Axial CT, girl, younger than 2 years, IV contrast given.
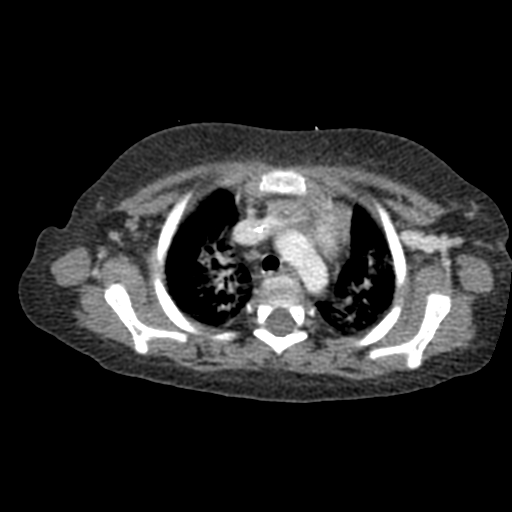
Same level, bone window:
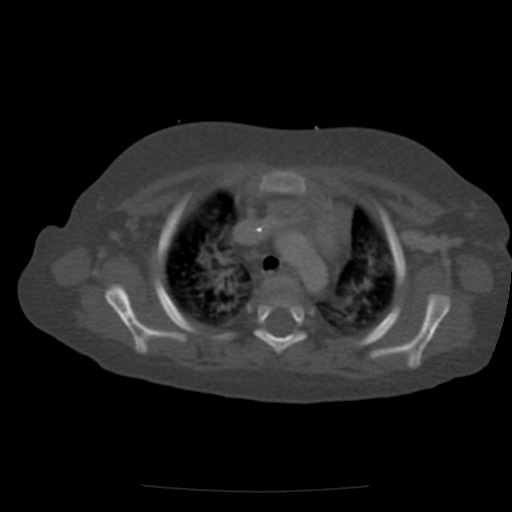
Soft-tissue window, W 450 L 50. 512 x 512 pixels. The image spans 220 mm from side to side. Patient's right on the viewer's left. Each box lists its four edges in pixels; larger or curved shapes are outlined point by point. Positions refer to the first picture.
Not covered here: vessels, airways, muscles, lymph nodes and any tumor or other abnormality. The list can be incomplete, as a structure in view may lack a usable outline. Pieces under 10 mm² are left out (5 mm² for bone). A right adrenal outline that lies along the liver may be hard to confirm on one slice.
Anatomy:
The right lung is at outline (219, 188) (232, 193) (238, 215) (229, 231) (227, 247) (217, 256) (221, 266) (215, 283) (219, 289) (234, 293) (240, 284) (235, 271) (242, 265) (249, 274) (250, 296) (237, 314) (213, 326) (194, 319) (177, 305) (167, 285) (165, 264) (180, 224) (204, 197). Esophagus at left=265, top=268, right=293, bottom=277. The thymus is at left=266, top=199, right=308, bottom=217. The spinal canal is at outline (277, 308) (286, 309) (293, 318) (291, 330) (288, 334) (284, 336) (277, 336) (272, 334) (268, 326) (268, 315) (271, 311). Left lung at outline (357, 206) (363, 206) (383, 232) (394, 274) (394, 292) (390, 305) (376, 322) (360, 331) (341, 334) (325, 323) (317, 304) (328, 293) (348, 253) (352, 217). The bones are at outline (113, 284) (119, 284) (124, 288) (129, 297) (131, 307) (137, 319) (141, 323) (154, 329) (174, 331) (184, 334) (185, 340) (180, 341) (170, 337) (151, 337) (146, 341) (147, 350) (145, 352) (138, 351) (135, 347) (132, 333) (106, 301) (104, 296) (105, 291); outline (156, 278) (159, 279) (177, 310) (193, 327) (195, 331) (188, 331) (182, 329) (168, 317) (159, 302) (155, 290) (154, 282); outline (186, 198) (184, 207) (175, 225) (175, 228) (169, 239) (168, 245) (160, 262) (157, 258) (157, 248) (163, 227) (172, 211) (178, 204); outline (260, 328) (263, 328) (271, 334) (279, 337) (283, 337) (295, 331) (305, 333) (306, 337) (286, 347) (278, 353) (271, 346) (254, 334) (254, 331); outline (279, 295) (288, 295) (295, 299) (295, 305) (301, 306) (303, 309) (303, 321) (300, 324) (297, 323) (290, 311) (286, 307) (281, 306) (275, 307) (268, 314) (263, 323) (260, 323) (258, 321) (258, 307) (260, 305) (267, 304) (274, 296); outline (276, 171) (291, 171) (301, 176) (304, 179) (303, 182) (305, 184) (305, 191) (298, 193) (291, 191) (280, 192) (264, 189) (261, 190) (260, 183) (262, 181) (262, 177) (264, 175); left=263, top=277, right=292, bottom=288; outline (396, 306) (400, 308) (399, 315) (396, 321) (387, 332) (376, 341) (361, 345) (359, 342) (376, 327); outline (433, 293) (447, 296) (450, 300) (450, 307) (449, 311) (440, 321) (432, 338) (422, 350) (419, 364) (414, 367) (410, 367) (407, 364) (408, 355) (403, 352) (372, 358) (370, 356) (372, 351) (380, 348) (401, 345) (411, 340) (418, 333) (425, 315) (427, 298); outline (380, 209) (386, 214) (397, 236) (403, 254) (405, 263) (405, 275) (402, 283) (400, 284) (398, 283) (394, 259) (380, 215). Skin surface: outline (197, 122) (229, 122) (277, 129) (349, 127) (380, 130) (425, 147) (481, 190) (510, 225) (507, 249) (511, 256) (507, 299) (510, 303) (486, 361) (465, 375) (398, 395) (339, 401) (274, 402) (183, 389) (117, 373) (37, 326) (22, 306) (19, 287) (39, 238) (60, 223) (82, 194) (132, 145) (160, 130).